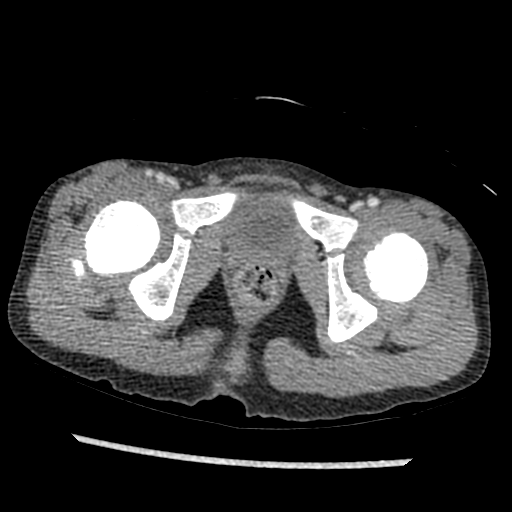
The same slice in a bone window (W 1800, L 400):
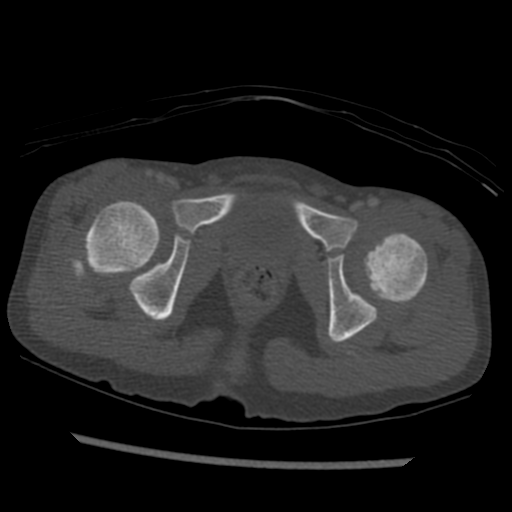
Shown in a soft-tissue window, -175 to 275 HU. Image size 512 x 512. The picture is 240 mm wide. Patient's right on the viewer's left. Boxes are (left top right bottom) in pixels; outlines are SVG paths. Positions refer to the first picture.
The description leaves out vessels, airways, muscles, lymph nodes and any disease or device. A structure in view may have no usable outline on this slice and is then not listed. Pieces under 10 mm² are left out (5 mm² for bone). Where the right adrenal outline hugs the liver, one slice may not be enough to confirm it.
Axial CT, male aged 5.
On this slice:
[{"structure": "right femoral head", "location": ["(71 258 84 275)", "outline M119 201L135 202L148 211L156 223L159 237L153 253L140 267L120 273L102 274L91 268L88 263L86 240L99 212Z"]},
{"structure": "urinary bladder", "location": ["outline M256 199L271 200L280 204L291 219L294 234L293 247L290 253L279 261L245 262L237 258L228 247L226 229L232 213L245 202Z"]},
{"structure": "rectum", "location": ["outline M251 264L268 266L276 273L279 279V297L276 303L265 311H243L234 304L230 295V281L233 274L242 266Z"]},
{"structure": "left femoral head", "location": ["outline M387 231H400L410 235L421 245L426 256V280L421 289L405 303H385L376 299L368 293L360 279L358 261L363 247L370 238Z"]},
{"structure": "other bones", "location": ["outline M175 234L190 241L187 261L172 313L163 320H154L146 315L136 303L130 292L129 284L138 274L147 271L159 262L163 263L170 256Z", "outline M226 192L233 193L236 197L231 209L221 219L211 224L199 226L192 234L188 230L181 228L176 223L172 210L173 201L183 198L207 197Z", "outline M294 200L302 201L327 213L355 220L357 222L356 230L345 247L333 248L326 251L324 244L319 239L313 238L300 225L292 204Z", "outline M339 254L344 255L343 274L347 285L352 292L360 295L376 308L377 317L350 338L334 342L327 333L329 321L327 259Z"]},
{"structure": "outer skin contour", "location": ["outline M231 157L294 162L348 184L419 196L452 215L475 244L487 278L490 346L479 376L465 388L431 401L358 417L287 422L257 417L227 399L179 404L130 395L60 369L22 344L10 323L9 297L30 219L51 184L66 174L105 160L198 163Z"]}]